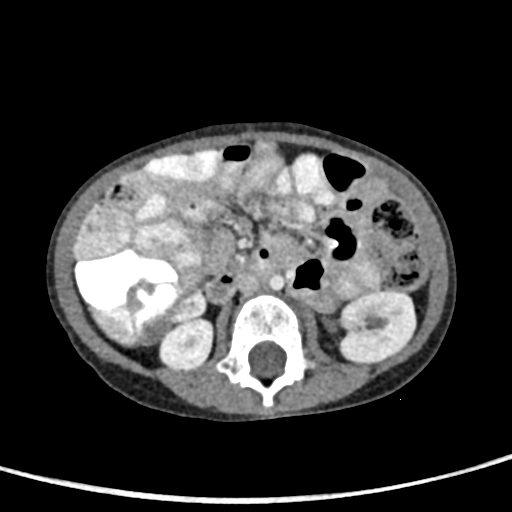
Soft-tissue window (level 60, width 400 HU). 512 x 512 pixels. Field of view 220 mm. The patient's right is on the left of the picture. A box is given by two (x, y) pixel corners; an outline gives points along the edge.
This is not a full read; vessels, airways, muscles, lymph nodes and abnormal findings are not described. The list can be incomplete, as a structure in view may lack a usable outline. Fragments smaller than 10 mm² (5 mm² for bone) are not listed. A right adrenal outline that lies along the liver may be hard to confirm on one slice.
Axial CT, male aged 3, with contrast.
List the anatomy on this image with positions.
[{"structure": "liver", "location": ["outline (93, 314) (101, 316) (121, 335) (135, 339) (136, 345) (134, 347) (131, 347) (117, 343) (112, 340) (95, 321)"]},
{"structure": "duodenum", "location": ["outline (234, 268) (245, 268) (247, 272) (237, 280) (236, 287) (231, 297) (223, 303) (214, 303) (209, 300) (205, 292) (206, 283) (211, 279)"]},
{"structure": "small intestine", "location": ["outline (254, 139) (276, 143) (287, 165) (306, 152) (314, 152) (318, 156) (326, 151) (343, 152) (367, 164) (390, 188) (389, 193) (379, 196) (368, 207) (362, 224) (363, 246) (378, 274) (375, 291) (348, 299) (330, 313) (319, 313) (302, 298) (286, 291) (292, 276) (288, 269) (274, 272) (263, 286) (247, 266) (259, 240) (259, 224) (263, 224) (270, 235) (291, 234) (312, 252) (320, 245) (322, 235) (312, 223) (271, 214) (262, 197) (229, 199) (219, 223) (234, 234) (235, 252) (228, 258) (223, 271) (204, 276) (190, 290) (185, 288) (172, 261) (141, 253) (135, 248) (136, 211) (151, 188) (148, 174) (143, 169) (148, 161) (158, 156) (208, 150)"]},
{"structure": "large intestine", "location": ["outline (134, 170) (145, 173) (149, 186) (133, 213) (131, 244) (134, 251) (169, 262) (177, 273) (183, 292) (189, 294) (200, 289) (206, 303) (201, 315) (177, 323) (158, 342) (147, 346) (141, 345) (135, 336) (120, 331) (102, 313) (92, 310) (83, 300) (74, 275) (77, 263) (73, 253) (74, 242) (90, 207) (105, 188)", "outline (388, 195) (397, 196) (410, 208) (423, 236) (428, 273) (424, 283) (415, 290) (383, 289) (380, 285) (379, 270) (366, 249) (366, 216) (378, 200)"]},
{"structure": "right kidney", "location": ["(159, 319)-(212, 370)"]},
{"structure": "left kidney", "location": ["outline (382, 291) (402, 292) (410, 298) (415, 314) (413, 333) (402, 348) (384, 359) (371, 363) (352, 361) (342, 354) (340, 348) (348, 330) (342, 311) (352, 301)"]},
{"structure": "skeleton", "location": ["outline (261, 295) (279, 299) (293, 312) (297, 320) (302, 354) (314, 363) (312, 368) (302, 373) (300, 379) (275, 392) (269, 406) (264, 405) (263, 395) (259, 391) (249, 386) (242, 387) (239, 382) (233, 383) (217, 368) (230, 352) (234, 325) (241, 309) (245, 303) with a hole (266, 339) (279, 344) (287, 354) (284, 374) (269, 388) (264, 388) (249, 374) (247, 359) (249, 350) (257, 342)"]},
{"structure": "outer skin contour", "location": ["outline (253, 121) (306, 124) (391, 157) (424, 185) (444, 218) (456, 268) (455, 304) (448, 328) (425, 367) (384, 397) (331, 412) (261, 421) (215, 422) (165, 413) (137, 403) (107, 384) (74, 348) (53, 311) (46, 283) (50, 238) (64, 206) (88, 178) (116, 158) (162, 138) (213, 124)"]}]